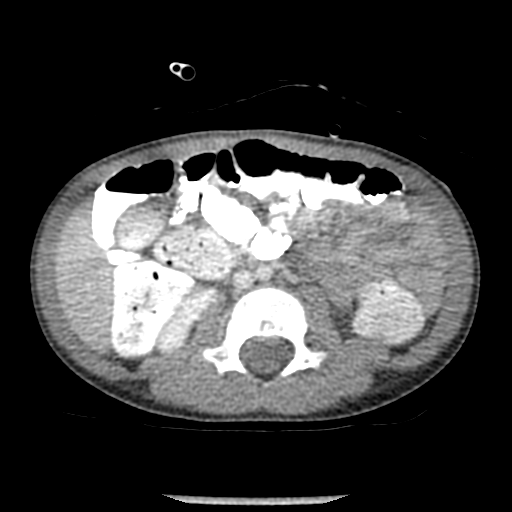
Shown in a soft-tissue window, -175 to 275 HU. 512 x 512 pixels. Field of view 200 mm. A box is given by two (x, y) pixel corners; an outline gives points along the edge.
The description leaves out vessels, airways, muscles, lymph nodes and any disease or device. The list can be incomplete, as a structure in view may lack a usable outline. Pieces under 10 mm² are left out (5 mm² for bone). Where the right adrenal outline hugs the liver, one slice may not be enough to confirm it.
Axial CT, 3-year-old male, with intravenous and oral contrast.
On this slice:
Liver: outline (88, 195) (91, 196) (91, 239) (107, 264) (111, 277) (109, 350) (105, 355) (88, 348) (72, 330) (60, 309) (54, 282) (54, 261) (60, 232) (70, 213). Small intestine at outline (254, 135) (285, 148) (356, 158) (388, 166) (401, 173) (437, 222) (444, 239) (448, 276) (439, 310) (428, 318) (421, 299) (407, 284) (394, 276) (381, 276) (360, 281) (355, 286) (353, 310) (347, 316) (333, 305) (322, 286) (306, 279) (287, 263) (272, 261) (238, 269) (234, 249) (216, 231) (189, 222) (169, 225) (168, 198) (176, 187) (178, 160) (192, 152) (221, 148). Large intestine: outline (160, 157) (174, 158) (177, 166) (175, 183) (166, 200) (167, 226) (191, 225) (210, 230) (230, 247) (234, 266) (227, 280) (205, 282) (192, 289) (157, 333) (150, 354) (130, 361) (118, 357) (111, 346) (114, 277) (92, 234) (93, 195) (102, 181) (121, 166); outline (386, 278) (392, 278) (411, 290) (418, 298) (425, 317) (425, 324) (420, 333) (400, 346) (387, 346) (359, 337) (351, 330) (358, 287) (365, 282). The right kidney is at outline (211, 286) (216, 288) (215, 300) (194, 321) (182, 345) (168, 353) (162, 353) (159, 351) (157, 347) (157, 338) (183, 302) (194, 292). The bones are at outline (259, 288) (286, 292) (302, 306) (307, 324) (303, 344) (311, 352) (324, 354) (316, 367) (298, 369) (283, 376) (281, 373) (293, 359) (296, 349) (289, 339) (280, 335) (254, 335) (242, 343) (238, 358) (245, 369) (244, 373) (236, 370) (219, 373) (215, 364) (204, 358) (202, 353) (205, 349) (219, 347) (224, 341) (231, 313) (239, 299). Skin surface at outline (199, 131) (244, 135) (287, 132) (337, 137) (400, 156) (438, 178) (452, 193) (470, 223) (480, 267) (473, 320) (463, 343) (450, 361) (423, 385) (383, 407) (354, 417) (313, 423) (201, 423) (162, 417) (103, 393) (73, 372) (47, 341) (36, 316) (30, 289) (32, 245) (46, 208) (58, 191) (87, 166) (147, 142).